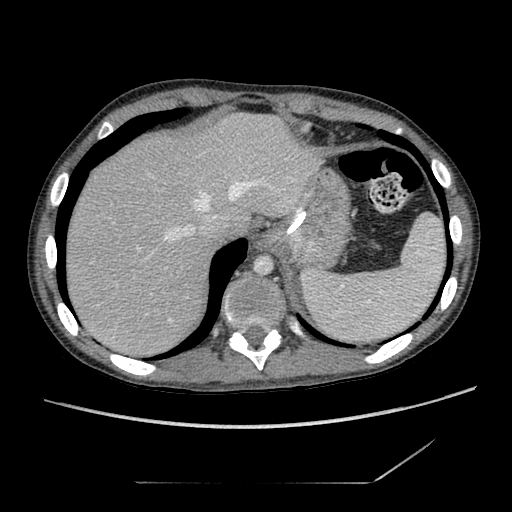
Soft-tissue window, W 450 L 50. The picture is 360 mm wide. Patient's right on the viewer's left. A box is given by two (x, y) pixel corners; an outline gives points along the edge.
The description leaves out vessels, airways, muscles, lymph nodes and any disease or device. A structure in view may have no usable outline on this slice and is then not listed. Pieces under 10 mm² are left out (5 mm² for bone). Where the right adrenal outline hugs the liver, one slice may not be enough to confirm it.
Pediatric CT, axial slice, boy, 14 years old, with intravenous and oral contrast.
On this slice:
Spinal canal: (245, 326)-(264, 344). Right lung: outline (176, 109) (182, 110) (178, 117) (167, 121) (158, 121) (124, 143) (88, 171) (71, 208) (65, 230) (65, 263) (63, 267) (65, 269) (66, 300) (58, 285) (56, 221) (72, 173) (95, 144) (108, 137) (129, 120) (153, 112); outline (240, 239) (243, 239) (247, 243) (245, 256) (233, 270) (229, 280) (225, 284) (219, 302) (219, 311) (211, 328) (207, 334) (192, 347) (170, 353) (170, 351) (179, 346) (200, 327) (208, 311) (212, 260) (220, 250). Left lung: outline (382, 131) (403, 138) (418, 150) (428, 166) (431, 175) (440, 186) (444, 198) (445, 211) (441, 205) (441, 202) (427, 171) (417, 157) (409, 149) (401, 145) (397, 145) (391, 141) (387, 141) (381, 136) (380, 132). Heart: (296, 123)-(309, 133). Liver: outline (236, 111) (281, 117) (297, 141) (319, 157) (321, 164) (305, 182) (289, 213) (269, 217) (253, 211) (247, 232) (224, 241) (215, 249) (207, 265) (199, 313) (178, 340) (144, 355) (127, 354) (105, 346) (85, 328) (68, 292) (67, 235) (89, 177) (100, 165) (137, 142) (160, 136) (191, 136). The spleen is at outline (424, 212) (431, 212) (439, 218) (444, 234) (441, 275) (426, 307) (399, 331) (370, 341) (340, 339) (323, 331) (306, 306) (300, 271) (311, 269) (349, 276) (397, 268) (401, 265) (400, 254) (412, 227). Stomach at outline (324, 167) (335, 170) (343, 177) (351, 204) (349, 239) (334, 265) (329, 269) (295, 267) (275, 251) (255, 247) (254, 238) (293, 212) (310, 179). The large intestine is at outline (381, 146) (396, 148) (409, 154) (424, 176) (424, 183) (419, 191) (390, 215) (380, 213) (373, 208) (367, 200) (366, 185) (348, 180) (336, 164) (337, 158) (342, 154). Bones: (45, 236)-(56, 268); (50, 173)-(67, 205); outline (60, 303) (62, 303) (69, 310) (77, 324) (78, 329) (75, 335) (73, 335) (66, 329) (58, 315) (57, 307); (98, 122)-(112, 137); outline (112, 354) (120, 355) (150, 364) (154, 367) (154, 369) (150, 373) (145, 375) (133, 374) (118, 367) (113, 363) (110, 359) (110, 356); (227, 312)-(232, 320); outline (274, 329) (280, 336) (280, 342) (268, 354) (261, 369) (258, 369) (256, 365) (246, 355) (233, 349) (230, 345) (230, 338) (232, 335) (235, 332) (239, 332) (247, 342) (247, 348) (249, 350) (262, 350) (265, 347) (263, 343) (265, 337); (292, 324)-(300, 333); outline (406, 334) (410, 334) (412, 338) (409, 343) (397, 353) (380, 362) (370, 363) (366, 360) (368, 356) (374, 354) (383, 345); (432, 160)-(450, 187); (441, 277)-(456, 309); (450, 216)-(462, 243). The skin surface is at outline (180, 78) (244, 84) (299, 84) (354, 92) (395, 108) (429, 136) (465, 180) (479, 220) (479, 254) (471, 288) (461, 311) (444, 334) (414, 357) (378, 375) (330, 385) (254, 393) (209, 394) (130, 385) (95, 371) (66, 351) (40, 314) (28, 279) (28, 233) (42, 186) (65, 149) (107, 104) (139, 86).